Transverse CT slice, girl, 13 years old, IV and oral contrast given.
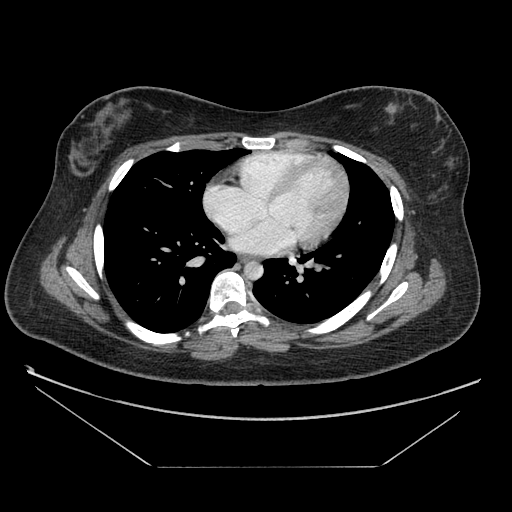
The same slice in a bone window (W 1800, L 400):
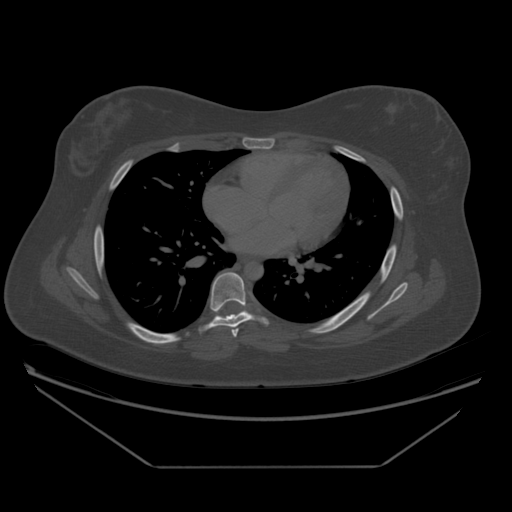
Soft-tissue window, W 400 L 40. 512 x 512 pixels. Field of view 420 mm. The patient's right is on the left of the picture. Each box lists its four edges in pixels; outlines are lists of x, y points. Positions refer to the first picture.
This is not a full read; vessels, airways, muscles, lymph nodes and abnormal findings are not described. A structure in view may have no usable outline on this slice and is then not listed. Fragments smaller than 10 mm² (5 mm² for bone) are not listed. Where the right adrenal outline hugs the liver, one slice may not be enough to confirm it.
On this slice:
Vertebral canal at left=223, top=301, right=240, bottom=313. The right lung is at outline (234, 148) (241, 148) (246, 153) (209, 178) (201, 195) (201, 207) (223, 237) (221, 242) (214, 237) (212, 239) (222, 250) (233, 254) (235, 262) (214, 275) (203, 310) (194, 321) (176, 331) (153, 331) (129, 315) (116, 298) (106, 276) (104, 219) (110, 198) (130, 169) (153, 154) (189, 150) (219, 152) with a hole (155, 177) (172, 187) (163, 186) (154, 179) with a hole (162, 245) (172, 250) (163, 252) (159, 248) with a hole (195, 255) (204, 255) (206, 261) (198, 268) (186, 268) (185, 263) with a hole (151, 257) (155, 257) (161, 262) (159, 264) (152, 262) with a hole (181, 275) (186, 279) (183, 286) (177, 282). The left lung is at outline (335, 154) (368, 166) (383, 183) (393, 211) (393, 231) (379, 268) (353, 300) (328, 317) (311, 323) (297, 323) (267, 309) (256, 298) (253, 288) (264, 274) (264, 262) (271, 258) (285, 258) (295, 269) (295, 280) (299, 284) (304, 280) (307, 269) (315, 272) (330, 269) (313, 257) (303, 261) (301, 258) (330, 241) (346, 213) (350, 181). The heart is at outline (269, 149) (326, 154) (342, 166) (347, 176) (347, 201) (333, 233) (317, 245) (291, 255) (270, 257) (228, 249) (225, 235) (203, 207) (204, 191) (215, 175) (249, 154). Esophagus: left=238, top=256, right=259, bottom=262. Right breast at outline (131, 87) (176, 92) (214, 104) (221, 113) (220, 124) (212, 131) (173, 135) (132, 145) (116, 157) (103, 179) (92, 187) (75, 187) (62, 180) (55, 160) (66, 128) (93, 101). Left breast: outline (363, 87) (416, 91) (433, 99) (445, 111) (459, 133) (468, 157) (465, 186) (455, 201) (435, 206) (419, 204) (412, 198) (396, 167) (381, 155) (332, 137) (295, 131) (285, 124) (286, 113) (293, 108). Bone at outline (66, 268) (73, 268) (77, 271) (97, 294) (97, 298) (93, 297) (82, 288) (73, 279); left=94, top=226, right=103, bottom=275; outline (128, 160) (132, 161) (131, 165) (116, 186) (110, 189) (109, 185) (114, 174); outline (130, 322) (158, 334) (173, 334) (179, 339) (176, 341) (163, 344) (154, 344) (151, 342) (147, 342) (138, 337) (129, 328) (128, 324); left=168, top=142, right=179, bottom=151; outline (243, 310) (250, 313) (256, 318) (264, 317) (268, 323) (265, 324) (257, 319) (243, 321) (236, 326) (238, 330) (235, 336) (231, 332) (232, 329) (229, 326) (224, 325) (202, 330) (199, 329) (209, 323) (216, 315) (225, 317) (231, 313) (237, 314); left=210, top=271, right=245, bottom=311; left=242, top=137, right=274, bottom=149; outline (366, 292) (369, 293) (369, 297) (366, 302) (349, 319) (341, 325) (335, 329) (323, 333) (315, 333) (310, 331) (323, 324); outline (335, 146) (342, 146) (347, 148) (360, 155) (365, 161) (349, 157) (336, 150) (334, 147); outline (403, 282) (406, 282) (408, 285) (401, 296) (382, 308) (371, 318) (368, 319) (367, 317) (386, 302) (392, 292); outline (393, 245) (396, 247) (395, 257) (387, 277) (383, 281) (381, 281) (382, 262) (387, 251); left=390, top=187, right=403, bottom=219. Body surface (skin): outline (133, 86) (168, 88) (230, 108) (255, 111) (292, 108) (359, 86) (407, 88) (433, 98) (457, 127) (469, 157) (463, 215) (477, 264) (480, 292) (477, 312) (468, 329) (449, 346) (400, 369) (366, 379) (297, 387) (211, 387) (150, 381) (104, 369) (22, 332) (6, 309) (4, 284) (18, 245) (52, 182) (58, 140) (73, 118) (90, 102).